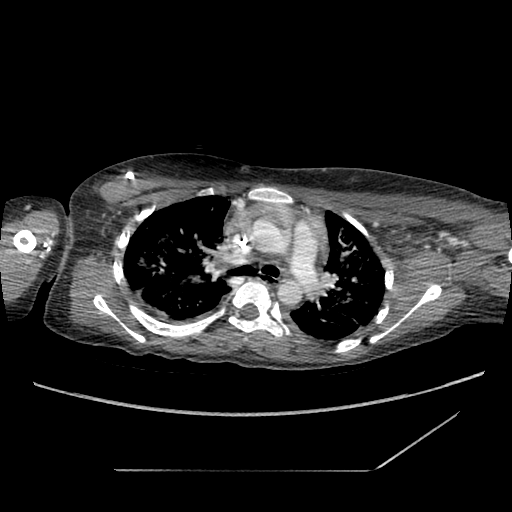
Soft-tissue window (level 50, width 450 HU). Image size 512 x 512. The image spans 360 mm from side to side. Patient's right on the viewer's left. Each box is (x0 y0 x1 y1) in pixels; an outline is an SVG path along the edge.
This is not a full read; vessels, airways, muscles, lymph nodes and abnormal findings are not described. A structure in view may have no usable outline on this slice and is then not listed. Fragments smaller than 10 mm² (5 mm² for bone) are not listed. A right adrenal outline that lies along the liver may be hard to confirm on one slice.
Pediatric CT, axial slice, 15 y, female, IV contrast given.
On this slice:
[{"structure": "spinal canal", "location": ["(242 304 257 318)"]},
{"structure": "right lung", "location": ["outline M209 195L227 198L229 208L223 223L222 241L207 251L202 265L213 281L221 279L229 289L208 311L174 319L147 303L130 287L124 273V254L133 233L152 213L177 202Z"]},
{"structure": "left lung", "location": ["outline M328 211L362 234L383 270V297L375 314L366 324L337 339L315 337L303 331L291 316L306 302L319 307L321 299L337 288L338 275L325 268L330 252L325 221Z"]},
{"structure": "thymus", "location": ["outline M264 203L278 204L288 207L291 209V213L288 215L275 212L260 213L247 219L237 229L233 231L226 230L230 221L238 212L255 204Z", "outline M313 214L318 215L325 226L327 244L326 249L323 253L321 252L318 236L310 220Z"]},
{"structure": "esophagus", "location": ["(257 273 279 287)"]},
{"structure": "bones", "location": ["(13 229 36 253)", "outline M97 295L101 296L106 305L117 319L105 312H101L94 305L93 300L94 297Z", "(113 262 123 282)", "(117 230 129 248)", "outline M122 324L133 332L142 336L144 338V341L141 342L136 339L126 330Z", "outline M130 306L136 307L159 322L178 326L192 324L215 314L216 315L222 309L223 313L209 322L198 332H194L183 336H170L162 335L149 330L134 316L131 312Z", "(136 206 154 220)", "(209 190 213 193)", "outline M247 282L259 283L266 288L270 301V305L266 310V313L269 318L281 328V335L276 336L266 329H254L246 332L229 321V318L232 316L240 321H253L260 314L257 306L251 301L245 303L241 307H237L233 303V299L236 294L235 290Z", "(249 188 291 202)", "(271 302 281 322)", "(282 324 289 333)", "(337 340 359 352)", "outline M344 214L349 215L357 221L365 229L367 235L351 223L345 217Z", "outline M398 322L399 323L386 334L374 342L370 341V339L373 336L382 334Z", "(377 307 388 323)", "(385 270 393 289)", "outline M432 285H438L440 287V294L435 299L424 302L418 306L401 321L400 320L417 304L427 289Z", "(508 250 510 261)"]},
{"structure": "skin surface", "location": ["outline M170 152H200L267 168L380 170L448 184L495 200L510 216L511 280L505 310L497 321L466 325L433 341L379 359L306 371L256 369L233 363H198L182 358L135 355L113 347L80 343L59 335L46 324L40 302L21 317L11 316L1 296L0 278L1 217L9 202L31 195L64 202L87 178L104 168L144 154Z"]}]